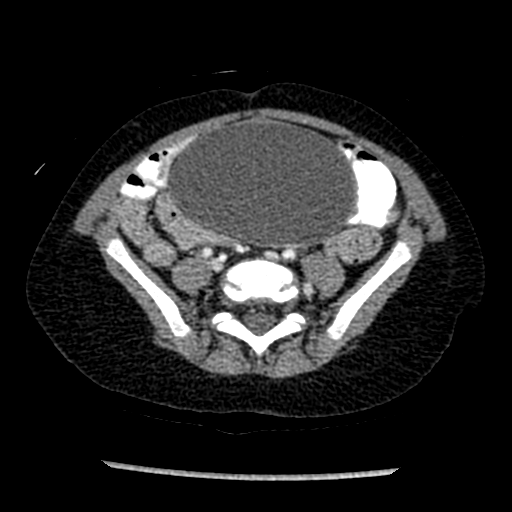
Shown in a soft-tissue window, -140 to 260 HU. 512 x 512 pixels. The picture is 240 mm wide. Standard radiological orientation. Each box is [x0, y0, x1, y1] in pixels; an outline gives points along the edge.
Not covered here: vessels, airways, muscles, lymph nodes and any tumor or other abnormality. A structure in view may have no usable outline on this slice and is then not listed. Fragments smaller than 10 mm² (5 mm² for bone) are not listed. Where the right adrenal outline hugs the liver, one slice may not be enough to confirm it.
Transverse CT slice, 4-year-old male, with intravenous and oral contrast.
Outlined structures:
Small intestine: outline 194,135 195,136 170,161 167,183 164,187 160,187 154,194 147,198 120,194 119,189 124,178 143,157; outline 336,137 347,137 371,151 388,167 393,176 393,204 381,229 372,222 350,223 358,212 360,189 351,159 332,140. Large intestine at outline 121,198 151,203 149,220 174,249 175,257 172,261 162,265 154,265 142,259 141,246 125,236 118,225 116,213; outline 164,189 169,191 173,203 187,219 210,230 236,238 238,240 237,245 235,247 199,245 183,249 172,233 159,219 157,214 156,199; [323, 227, 382, 264]; [388, 208, 401, 225]. Urinary bladder: outline 251,123 306,130 336,146 349,161 355,176 356,206 352,215 329,231 285,243 247,239 188,216 177,204 171,189 171,171 178,157 209,134. Bones: outline 115,239 121,242 127,254 138,268 175,304 181,319 189,328 189,330 183,336 177,336 174,334 154,299 141,284 108,253 107,248 109,243; outline 222,312 228,313 233,319 239,322 256,336 262,336 282,322 291,313 299,314 304,319 304,322 299,325 300,329 297,331 291,332 273,340 263,351 257,353 243,339 217,328 218,324 214,323 212,320 217,314; [224, 261, 297, 302]; outline 399,242 403,242 408,248 410,257 392,272 368,296 358,308 341,335 337,339 331,337 328,329 333,324 340,308 380,269. The skin surface is at outline 278,82 305,83 352,97 392,122 427,155 454,190 477,236 485,276 479,300 460,322 444,354 419,383 401,396 360,413 319,419 288,419 253,413 197,413 149,403 97,385 56,349 34,318 27,300 26,279 30,262 56,208 94,152 124,123 147,108 210,89 248,90.